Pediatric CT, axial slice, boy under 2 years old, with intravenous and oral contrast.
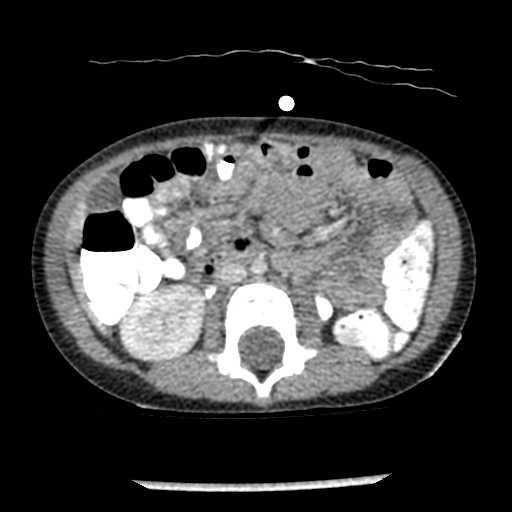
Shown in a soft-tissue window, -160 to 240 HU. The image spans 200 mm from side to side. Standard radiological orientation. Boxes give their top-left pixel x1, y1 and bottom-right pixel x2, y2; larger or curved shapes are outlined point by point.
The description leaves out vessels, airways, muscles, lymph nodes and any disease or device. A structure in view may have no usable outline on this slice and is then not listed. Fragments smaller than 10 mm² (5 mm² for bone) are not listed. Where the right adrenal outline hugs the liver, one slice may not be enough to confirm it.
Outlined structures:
The liver is at outline [78, 202, 81, 203, 85, 211, 79, 229, 77, 243, 77, 255, 83, 278, 81, 281, 82, 286, 89, 308, 97, 320, 107, 330, 109, 334, 107, 337, 92, 324, 82, 309, 74, 293, 66, 265, 64, 252, 66, 227, 70, 215]. Gallbladder: x1=82 y1=174 x2=119 y2=210. Duodenum: outline [222, 248, 229, 251, 231, 255, 230, 259, 221, 267, 217, 280, 209, 287, 201, 288, 198, 285, 198, 278, 202, 269, 203, 259, 209, 253]. The small intestine is at outline [263, 137, 287, 143, 313, 141, 348, 146, 385, 156, 399, 166, 421, 219, 383, 257, 380, 283, 384, 294, 380, 304, 335, 306, 318, 288, 292, 283, 274, 270, 266, 248, 242, 258, 235, 258, 227, 247, 212, 249, 202, 258, 197, 280, 192, 283, 188, 280, 188, 265, 172, 249, 163, 226, 171, 207, 149, 194, 121, 195, 120, 168, 144, 152, 167, 151, 178, 143, 216, 140, 247, 144]. Large intestine: outline [143, 196, 169, 206, 161, 225, 171, 250, 185, 263, 187, 275, 180, 281, 168, 279, 161, 286, 136, 297, 115, 325, 105, 325, 96, 317, 86, 297, 78, 249, 80, 230, 87, 212, 111, 210, 125, 197]; outline [424, 220, 429, 221, 434, 230, 434, 263, 425, 305, 411, 338, 398, 352, 383, 359, 374, 359, 337, 341, 332, 328, 339, 310, 350, 305, 383, 304, 384, 259]. Right kidney: outline [170, 284, 189, 284, 203, 293, 204, 315, 197, 340, 188, 351, 172, 359, 150, 361, 134, 357, 122, 343, 120, 322, 136, 299]. Skeleton: outline [258, 282, 273, 286, 286, 294, 296, 321, 297, 343, 307, 350, 316, 351, 315, 355, 303, 363, 300, 373, 281, 377, 271, 385, 264, 397, 260, 397, 254, 385, 245, 379, 232, 378, 229, 374, 221, 373, 218, 363, 209, 357, 221, 354, 226, 346, 226, 312, 231, 297, 238, 288] with a hole [257, 324, 270, 325, 280, 333, 285, 342, 283, 365, 262, 384, 239, 365, 237, 348, 243, 332]. Outer skin contour at outline [220, 116, 295, 116, 358, 126, 417, 149, 442, 172, 469, 220, 475, 246, 475, 287, 458, 341, 426, 379, 398, 395, 362, 405, 266, 413, 197, 413, 150, 409, 120, 399, 91, 383, 63, 357, 42, 322, 32, 286, 34, 231, 48, 197, 74, 168, 117, 140, 177, 120].